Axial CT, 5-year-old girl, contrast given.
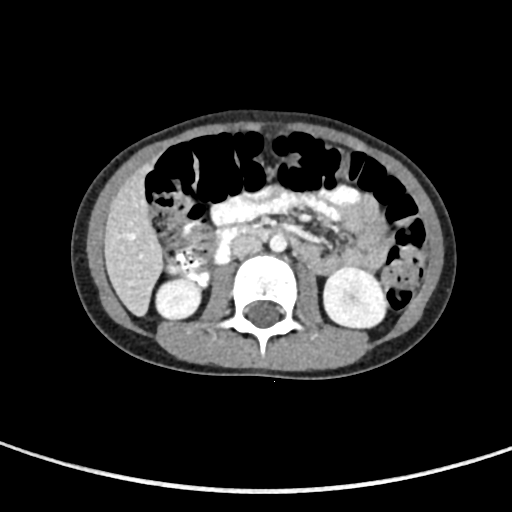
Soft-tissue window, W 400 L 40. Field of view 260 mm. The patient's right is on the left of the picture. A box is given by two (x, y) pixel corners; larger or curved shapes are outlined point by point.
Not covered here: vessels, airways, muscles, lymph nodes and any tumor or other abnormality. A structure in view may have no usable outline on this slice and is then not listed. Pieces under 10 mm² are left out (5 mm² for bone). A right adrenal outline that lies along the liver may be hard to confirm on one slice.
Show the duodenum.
Outline (232, 225) (248, 225) (255, 228) (268, 229) (282, 227) (289, 233) (290, 236) (287, 237) (283, 233) (278, 232) (271, 235) (265, 241) (262, 241) (258, 237) (248, 233) (240, 234) (236, 236) (231, 242) (230, 260) (223, 265) (216, 265) (214, 263) (214, 256) (217, 246) (216, 231) (220, 228).
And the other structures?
- Liver: outline (154, 156) (153, 163) (142, 177) (142, 196) (149, 225) (161, 249) (162, 266) (147, 309) (142, 316) (138, 316) (122, 302) (110, 281) (104, 257) (104, 238) (110, 209) (119, 190) (137, 169)
- Small bowel: outline (341, 184) (366, 194) (373, 201) (391, 239) (379, 267) (374, 271) (360, 266) (340, 267) (327, 275) (313, 271) (293, 248) (292, 238) (318, 245) (324, 256) (340, 253) (354, 243) (355, 237) (339, 222) (329, 220) (306, 205) (297, 204) (286, 213) (265, 214) (221, 227) (217, 227) (211, 218) (213, 206) (241, 195) (256, 194) (269, 185) (290, 193) (309, 194) (333, 192)
- Large bowel: outline (296, 129) (317, 135) (332, 146) (367, 152) (396, 174) (415, 199) (428, 237) (425, 273) (412, 300) (403, 309) (394, 311) (388, 307) (382, 284) (384, 260) (393, 244) (382, 208) (368, 193) (344, 179) (332, 190) (294, 192) (280, 187) (274, 176) (276, 158) (268, 150) (256, 158) (267, 174) (263, 188) (252, 193) (242, 192) (206, 208) (215, 240) (207, 284) (201, 287) (191, 278) (166, 270) (163, 241) (151, 225) (144, 193) (144, 179) (159, 154) (171, 144) (211, 132) (259, 130) (273, 136)
- Right kidney: outline (175, 279) (186, 279) (194, 282) (199, 289) (200, 299) (195, 310) (186, 317) (180, 319) (169, 319) (162, 316) (158, 312) (155, 298) (158, 289) (164, 283)
- Left kidney: outline (348, 267) (369, 273) (383, 293) (384, 316) (371, 327) (351, 328) (343, 326) (332, 320) (326, 311) (323, 297) (326, 281) (334, 272)
- Bone: outline (256, 256) (274, 257) (286, 263) (290, 268) (296, 290) (290, 316) (300, 326) (284, 334) (271, 335) (265, 343) (263, 353) (260, 350) (259, 340) (253, 333) (238, 331) (233, 326) (226, 329) (220, 325) (236, 314) (233, 290) (238, 270) (244, 262) with a hole (257, 299) (276, 301) (286, 311) (286, 317) (271, 327) (257, 328) (242, 316) (243, 307)
- Body surface (skin): outline (237, 109) (303, 112) (339, 120) (401, 152) (431, 182) (445, 206) (453, 230) (455, 275) (441, 315) (406, 352) (373, 369) (328, 379) (206, 375) (169, 369) (138, 359) (112, 343) (92, 322) (74, 282) (71, 241) (78, 208) (95, 177) (116, 155) (142, 138) (194, 118)